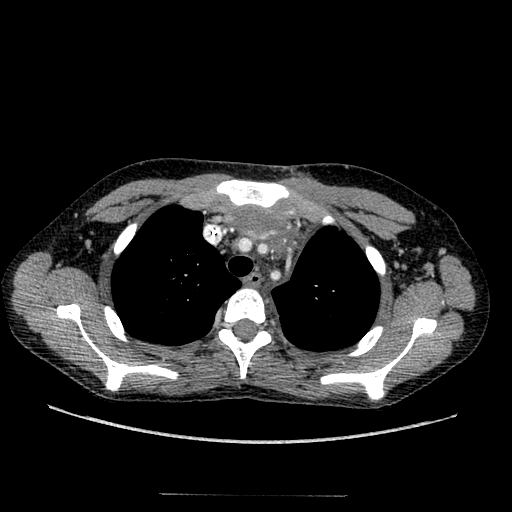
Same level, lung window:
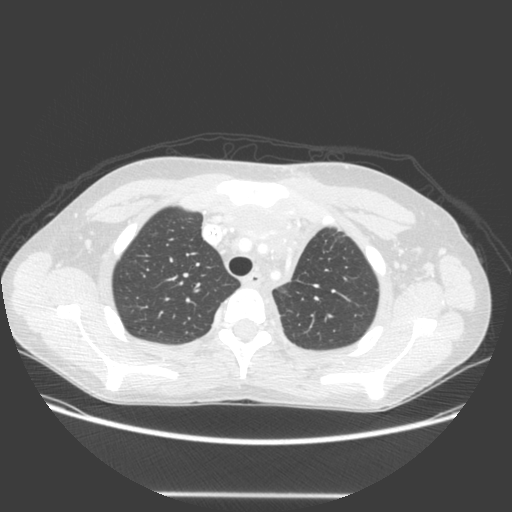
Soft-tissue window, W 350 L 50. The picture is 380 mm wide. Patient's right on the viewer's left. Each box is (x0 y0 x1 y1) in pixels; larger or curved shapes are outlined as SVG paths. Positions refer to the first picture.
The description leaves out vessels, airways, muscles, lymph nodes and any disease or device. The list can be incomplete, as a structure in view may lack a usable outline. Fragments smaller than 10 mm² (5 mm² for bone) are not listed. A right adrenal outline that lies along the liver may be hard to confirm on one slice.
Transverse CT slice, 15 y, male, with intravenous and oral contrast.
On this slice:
| Structure | Location |
|---|---|
| Right lung | outline M168 206H178L202 216L201 237L218 252L227 273L239 281V286L215 310L209 330L191 341L175 345L130 334L118 314L112 294V273L122 253L147 221Z |
| Spinal canal | (235 318 255 339) |
| Esophagus | (242 271 262 287) |
| Left lung | outline M326 227L348 236L363 253L377 279L379 298L371 324L356 341L334 349H305L284 334L272 292L290 281L306 245Z |
| Bones | outline M70 304H76L79 307L81 326L88 338L104 355L111 360L128 366L156 365L175 372L177 374L175 378L148 372H130L122 377L121 382L117 388H108L106 385L108 370L103 359L86 341L80 327L74 320L70 318H61L57 314L56 310L58 306Z; outline M106 307L110 308L118 317L123 329V335L125 340L117 337L107 324L104 311Z; outline M133 224H135L134 234L127 244L119 252L116 253L114 251V246L118 238L126 228Z; (217 180 288 207); outline M223 329L230 330L237 340L244 344L251 342L261 331L268 333L271 338L268 343L259 347L253 353L249 359V363L247 365L244 377L240 375V365L234 353L230 347L219 338L218 333Z; (225 289 265 323); outline M422 317L435 320V328L430 333L420 334L414 340L406 353L388 371L382 382L383 394L380 397L372 398L368 394L366 387L358 381L332 382L325 384L322 383V377L330 374L368 373L381 369L393 361L404 350L412 336L413 325L415 321Z; (324 216 331 222); outline M379 326L381 327L382 331L375 343L362 354L351 355L352 352L358 348V345L362 338L369 331Z; outline M367 247H371L379 253L384 264L385 270L383 273L377 271L368 259L366 254Z |
| Skin surface | outline M157 158L268 165L340 163L373 170L403 184L453 220L481 267L487 283L489 312L479 343L465 359L428 385L390 407L369 411L269 403L246 398L180 404L121 403L89 393L39 360L16 338L2 297L1 278L24 245L94 184L120 168Z |